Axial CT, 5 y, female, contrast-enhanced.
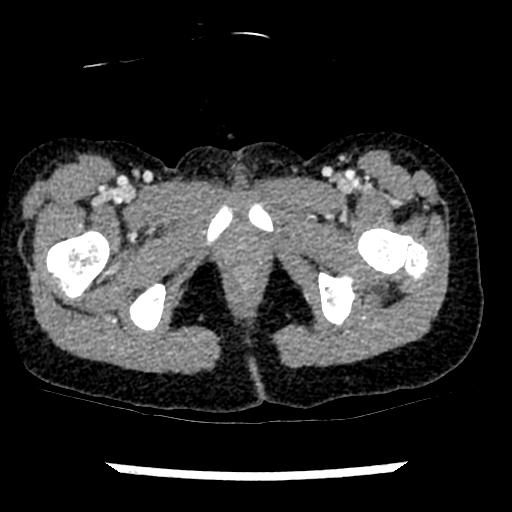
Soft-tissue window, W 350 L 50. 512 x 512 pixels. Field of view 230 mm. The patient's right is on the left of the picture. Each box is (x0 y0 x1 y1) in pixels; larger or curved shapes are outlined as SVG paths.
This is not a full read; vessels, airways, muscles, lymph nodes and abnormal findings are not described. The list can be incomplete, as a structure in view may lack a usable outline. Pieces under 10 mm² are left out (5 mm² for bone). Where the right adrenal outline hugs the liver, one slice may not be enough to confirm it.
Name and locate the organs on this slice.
Right proximal femur: outline M90 230L98 231L105 237L110 249L109 258L104 268L84 292L80 296L72 298L60 289V280L48 271L47 254L55 244Z
Rectum: (234 266 256 290)
Left proximal femur: outline M375 228L387 229L400 235H408L425 247L428 262L420 277L415 278L411 276L403 267L392 274L382 273L373 268L362 257L358 251V239L363 232Z
Other bones: (130 284 165 330); (207 206 232 241); (249 204 272 231); (318 273 354 324)
Skin surface: outline M365 132H394L425 144L451 167L469 200L477 232L482 316L473 345L448 373L414 389L349 397L312 408L265 406L235 414H209L140 407L78 393L42 380L28 367L1 302L0 240L1 209L20 162L31 150L65 137L113 140L134 145L172 169L186 153L201 146L238 150L254 143L271 142L287 147L307 160L338 138Z